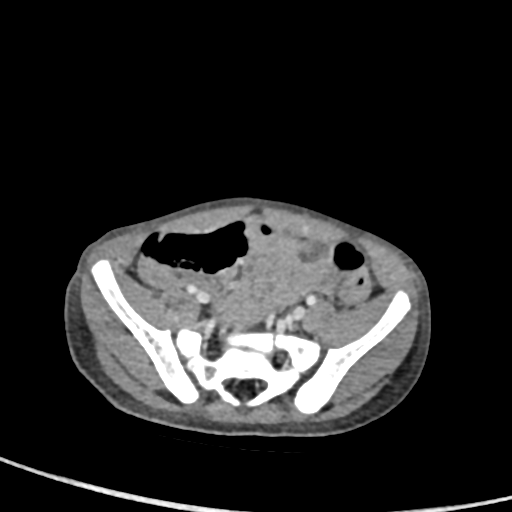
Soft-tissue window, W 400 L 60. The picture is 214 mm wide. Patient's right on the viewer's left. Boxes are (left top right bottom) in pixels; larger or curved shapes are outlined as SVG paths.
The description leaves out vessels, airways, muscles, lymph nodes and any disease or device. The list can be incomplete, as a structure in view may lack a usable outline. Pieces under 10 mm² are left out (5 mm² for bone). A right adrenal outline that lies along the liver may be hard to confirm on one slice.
Transverse CT slice, female, 4 years old, with contrast.
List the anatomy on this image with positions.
Large intestine: outline M238 218L247 224L250 251L227 283L214 288L188 284L162 289L138 278V249L151 231L201 232Z; (258 222 274 237); (331 238 371 306)
Small intestine: outline M255 211L290 235L332 243L329 261L337 272L336 294L310 291L250 325L231 328L213 318L210 293L233 281L252 255L250 228L245 217Z with a hole M261 221L273 226L275 234L271 238L266 239L258 232L257 225Z
Bones: outline M100 260H107L109 263L122 295L133 310L156 329L170 331L178 359L198 394L194 401L185 403L166 387L143 346L109 305L92 273V267Z; outline M185 328L200 335L199 354L209 362H215L232 347L228 338L236 334L270 333L274 340L278 334L294 336L317 344L319 354L308 368L299 372L298 378L290 387L257 405L248 403L267 388L265 380L257 377H229L222 380L223 389L239 403L234 405L225 401L215 389L201 385L188 367L190 359L180 351L176 343L178 333Z with a hole M274 344L289 352L293 366L289 370L276 371L265 358L264 354Z; outline M399 291L407 295L410 304L403 317L382 339L349 367L324 404L312 413L300 411L294 402L298 390L315 374L328 350L343 347L365 335L380 320Z
Skin surface: outline M231 197L273 199L317 210L390 242L418 267L430 301L429 348L412 388L384 415L351 431L324 437L278 439L204 435L163 427L120 411L80 372L66 340L64 303L68 284L85 250L116 228L154 220L202 202Z